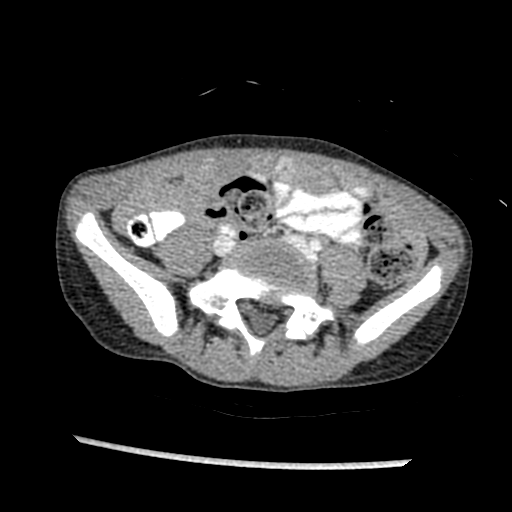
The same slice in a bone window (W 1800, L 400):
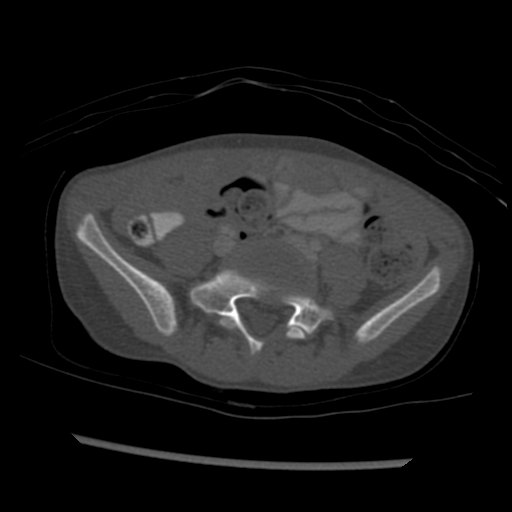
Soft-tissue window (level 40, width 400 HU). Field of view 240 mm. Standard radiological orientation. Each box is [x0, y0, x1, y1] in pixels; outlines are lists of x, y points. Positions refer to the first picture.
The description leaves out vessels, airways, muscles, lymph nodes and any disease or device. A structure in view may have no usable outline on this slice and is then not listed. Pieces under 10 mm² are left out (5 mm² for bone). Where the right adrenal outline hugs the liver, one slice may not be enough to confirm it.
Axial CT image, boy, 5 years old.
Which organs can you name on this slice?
Large intestine and small intestine.
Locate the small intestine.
Outline 274,180 286,180 299,190 318,195 352,185 365,188 369,197 362,206 361,214 364,244 361,247 353,247 336,243 324,234 301,233 288,227 277,214 276,199 270,187 270,183.
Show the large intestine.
Outline 232,164 255,166 267,177 274,200 274,214 286,227 285,236 236,242 225,235 184,226 157,244 144,247 114,228 111,219 114,208 132,188 185,170; outline 382,194 394,196 413,213 423,229 427,243 424,263 407,280 394,287 386,287 374,281 366,272 363,261 367,246 363,228 364,207 370,198.
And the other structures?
Bones: outline 87,213 93,215 104,237 126,261 160,282 169,292 174,302 177,324 173,333 167,336 160,332 135,290 110,265 78,239 76,236 78,224; outline 223,269 236,270 247,278 259,279 269,286 257,298 240,297 235,301 241,321 247,332 264,343 261,349 253,354 250,353 248,342 238,328 229,328 222,325 219,322 220,315 207,313 191,300 190,291 192,288 208,281; [282, 294, 332, 338]; outline 436,265 441,271 439,289 434,294 404,312 378,336 365,343 359,343 355,336 357,329 376,312 410,290
Skin surface: outline 224,134 300,136 337,144 415,184 459,217 471,242 469,284 453,330 428,362 403,377 372,385 292,392 236,390 209,385 167,363 114,353 90,335 68,305 58,277 55,233 64,190 75,177 87,170 187,141